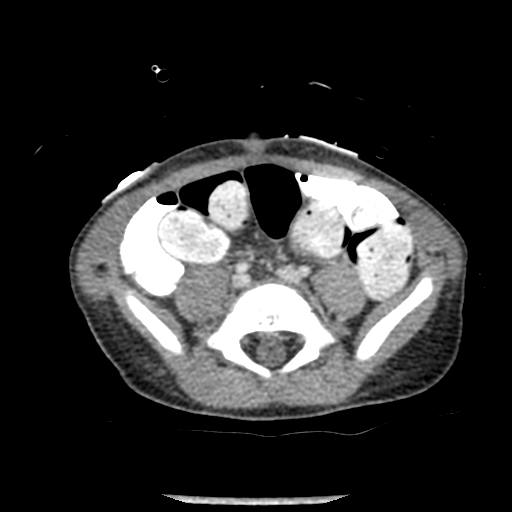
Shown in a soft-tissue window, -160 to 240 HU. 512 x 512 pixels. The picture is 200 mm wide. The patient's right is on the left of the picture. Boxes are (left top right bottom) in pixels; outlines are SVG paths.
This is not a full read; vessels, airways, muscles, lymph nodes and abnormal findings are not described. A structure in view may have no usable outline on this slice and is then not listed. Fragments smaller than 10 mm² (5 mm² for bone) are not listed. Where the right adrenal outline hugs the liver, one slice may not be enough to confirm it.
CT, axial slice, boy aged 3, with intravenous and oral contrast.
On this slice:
The large bowel is at outline M255 161L277 162L291 169L304 195L311 200L329 202L353 231L403 216L414 244L411 271L404 287L380 302L375 301L367 294L358 271L341 257L300 258L290 250L286 239H267L252 217L243 229L231 236L226 252L216 264L205 265L183 259V273L171 294L153 297L139 290L120 265L118 245L126 223L140 205L160 190L174 188L177 191L178 185L189 180Z. Small bowel at outline M297 172L350 180L374 188L391 201L399 214L374 225L353 229L329 201L313 199L305 194L296 177Z. Bone at outline M129 292L163 323L176 337L180 345L179 353L173 352L164 347L134 314L126 300V297Z; outline M265 284H278L294 290L333 339L319 348L316 358L289 371H282L304 347L306 340L301 333L280 329L256 330L244 334L238 341L241 350L250 360L265 368L270 374L268 377L227 359L220 349L208 344V339L219 330L237 301L247 291Z; outline M426 277L430 278L431 280L432 289L429 295L401 318L390 330L372 355L366 359H360L357 356V352L368 332L382 318L405 300L417 285Z. Body surface (skin): outline M245 136H304L345 148L419 194L456 229L466 252L462 335L452 365L435 384L404 399L316 418L250 422L197 415L167 407L140 395L121 378L92 335L72 292L69 260L80 230L103 199L134 172L200 144Z.